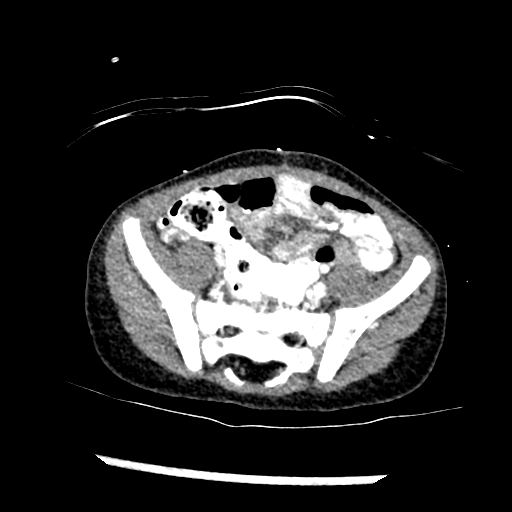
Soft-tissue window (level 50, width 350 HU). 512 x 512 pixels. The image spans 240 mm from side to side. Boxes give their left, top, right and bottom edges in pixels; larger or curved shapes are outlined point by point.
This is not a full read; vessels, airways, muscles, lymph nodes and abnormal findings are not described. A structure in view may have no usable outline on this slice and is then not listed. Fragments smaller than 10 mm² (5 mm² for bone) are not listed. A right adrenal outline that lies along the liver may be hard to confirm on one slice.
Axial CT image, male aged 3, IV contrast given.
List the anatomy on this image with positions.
| Structure | Location |
|---|---|
| Large intestine | outline (220, 182) (241, 185) (241, 194) (227, 209) (227, 215) (246, 240) (269, 259) (280, 263) (309, 263) (322, 246) (334, 248) (333, 262) (319, 264) (320, 277) (307, 286) (298, 303) (236, 300) (226, 288) (223, 274) (225, 250) (220, 243) (203, 241) (189, 234) (187, 240) (175, 244) (159, 236) (155, 223) (162, 214) (167, 215) (166, 210) (174, 199) (200, 184) |
| Small intestine | outline (283, 170) (374, 206) (395, 240) (397, 261) (383, 271) (372, 273) (338, 263) (336, 248) (330, 244) (319, 246) (309, 261) (283, 262) (261, 252) (248, 240) (228, 211) (242, 196) (244, 179) |
| Bones | outline (129, 217) (139, 220) (140, 233) (153, 264) (171, 284) (192, 297) (192, 317) (196, 324) (198, 300) (228, 309) (243, 307) (246, 310) (265, 308) (270, 312) (288, 314) (326, 313) (330, 317) (327, 338) (333, 331) (336, 310) (358, 307) (383, 295) (401, 279) (416, 256) (425, 258) (430, 270) (410, 294) (378, 316) (372, 322) (376, 325) (362, 332) (328, 381) (322, 382) (317, 377) (326, 341) (314, 347) (298, 331) (284, 331) (279, 338) (281, 343) (290, 348) (308, 348) (314, 360) (306, 371) (292, 372) (283, 383) (267, 386) (266, 382) (287, 368) (285, 362) (275, 359) (257, 361) (229, 352) (210, 363) (200, 348) (201, 367) (196, 371) (188, 368) (161, 300) (132, 259) (122, 227) with a hole (226, 322) (240, 325) (242, 331) (236, 338) (222, 339) (213, 334); left=224, top=368, right=242, bottom=385 |
| Skin surface | outline (250, 149) (302, 151) (341, 164) (404, 210) (436, 243) (446, 279) (445, 331) (431, 371) (410, 393) (386, 403) (333, 412) (256, 410) (169, 397) (140, 389) (116, 376) (99, 357) (86, 319) (85, 284) (90, 251) (105, 221) (122, 203) (152, 186) (222, 156) |